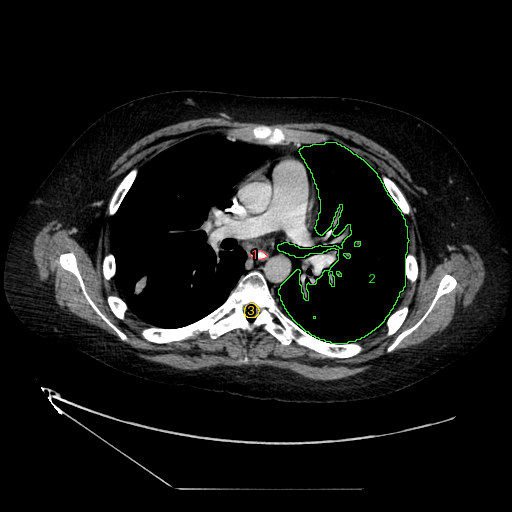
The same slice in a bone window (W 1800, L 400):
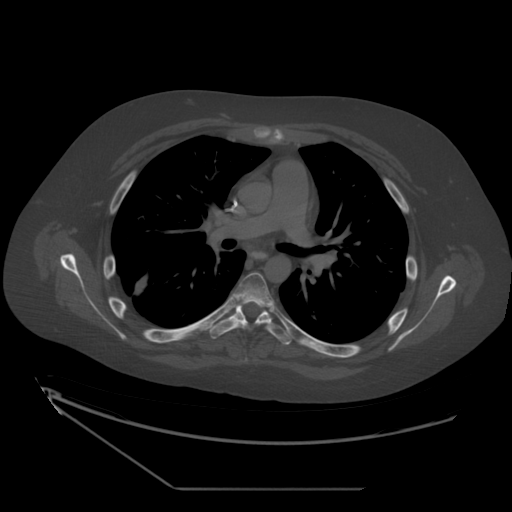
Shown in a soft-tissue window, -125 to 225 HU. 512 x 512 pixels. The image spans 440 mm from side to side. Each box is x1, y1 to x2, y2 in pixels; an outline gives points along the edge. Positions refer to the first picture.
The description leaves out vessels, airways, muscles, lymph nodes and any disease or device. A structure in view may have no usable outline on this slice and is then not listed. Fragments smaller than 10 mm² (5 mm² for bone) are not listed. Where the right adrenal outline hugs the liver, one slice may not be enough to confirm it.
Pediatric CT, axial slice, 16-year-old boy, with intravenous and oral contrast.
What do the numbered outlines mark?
1: esophagus
2: left lung
3: vertebral canal
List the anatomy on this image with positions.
Vertebral canal: outline [250, 303, 255, 304, 259, 309, 258, 314, 255, 317, 247, 317, 244, 314, 245, 306]
Right lung: outline [202, 134, 268, 148, 270, 154, 237, 180, 222, 207, 212, 203, 207, 208, 207, 216, 198, 227, 168, 229, 165, 232, 203, 232, 205, 242, 215, 255, 214, 273, 220, 262, 220, 253, 225, 250, 222, 242, 227, 238, 236, 242, 235, 247, 245, 253, 245, 260, 241, 274, 219, 306, 186, 325, 162, 327, 143, 317, 122, 288, 110, 244, 112, 224, 141, 170, 161, 152] with a hole [145, 274, 148, 275, 148, 284, 136, 296, 133, 286]
Left lung: outline [325, 142, 344, 146, 377, 173, 405, 219, 409, 240, 405, 255, 405, 286, 393, 308, 378, 327, 347, 343, 331, 343, 305, 331, 288, 314, 278, 294, 280, 285, 299, 269, 301, 291, 307, 300, 306, 284, 314, 284, 322, 272, 338, 259, 338, 250, 334, 248, 295, 257, 279, 251, 278, 244, 288, 242, 300, 248, 336, 245, 341, 248, 351, 233, 348, 224, 338, 235, 332, 234, 338, 223, 341, 204, 331, 226, 322, 235, 314, 228, 320, 211, 318, 190, 298, 151, 303, 146] with a hole [330, 271, 334, 277, 333, 286, 329, 282]
Esophagus: outline [253, 250, 261, 250, 267, 255, 267, 257, 262, 259, 254, 259, 249, 255, 250, 252]
Bone: outline [64, 253, 72, 253, 75, 256, 77, 268, 81, 276, 86, 293, 99, 311, 110, 323, 125, 335, 125, 339, 122, 339, 117, 332, 92, 307, 87, 300, 76, 276, 71, 272, 65, 270, 60, 265, 59, 257]; outline [110, 255, 114, 259, 115, 270, 114, 273, 108, 279, 106, 279, 103, 273, 103, 263, 105, 258]; outline [111, 296, 120, 299, 126, 305, 122, 318, 116, 316, 112, 311, 108, 303, 108, 298]; outline [133, 171, 135, 172, 135, 176, 131, 185, 123, 196, 116, 210, 113, 213, 110, 213, 110, 203, 116, 190, 123, 180]; outline [252, 272, 257, 272, 263, 277, 276, 308, 301, 330, 329, 344, 355, 344, 360, 348, 359, 351, 342, 358, 321, 354, 298, 344, 293, 338, 284, 345, 266, 329, 265, 323, 254, 323, 263, 310, 269, 309, 252, 301, 242, 306, 248, 326, 234, 328, 215, 338, 212, 338, 207, 330, 198, 329, 183, 339, 164, 343, 150, 341, 143, 335, 143, 332, 150, 328, 176, 329, 201, 320, 222, 306, 237, 290, 243, 278]; outline [258, 127, 267, 127, 272, 131, 278, 128, 282, 131, 284, 138, 278, 142, 268, 142, 268, 136, 265, 138, 257, 138, 254, 135, 253, 130]; outline [385, 178, 391, 181, 396, 186, 405, 199, 409, 207, 409, 211, 406, 213, 400, 208, 387, 189, 384, 183]; outline [403, 308, 407, 309, 407, 313, 404, 320, 395, 332, 389, 334, 389, 327, 387, 323, 388, 319, 394, 313]; outline [446, 274, 450, 275, 455, 279, 456, 286, 450, 292, 441, 295, 421, 323, 411, 333, 403, 338, 393, 349, 389, 351, 388, 348, 395, 341, 396, 338, 402, 332, 413, 327, 424, 316, 435, 297, 441, 279]; outline [408, 256, 412, 256, 417, 265, 417, 276, 414, 280, 410, 279, 406, 274, 406, 259]
Body surface (skin): outline [175, 90, 206, 90, 246, 96, 355, 98, 407, 112, 432, 125, 451, 142, 468, 165, 510, 248, 510, 289, 499, 324, 463, 356, 408, 387, 378, 397, 333, 403, 255, 399, 159, 383, 114, 369, 29, 329, 12, 311, 2, 288, 2, 269, 8, 245, 23, 209, 68, 148, 97, 119, 126, 102]